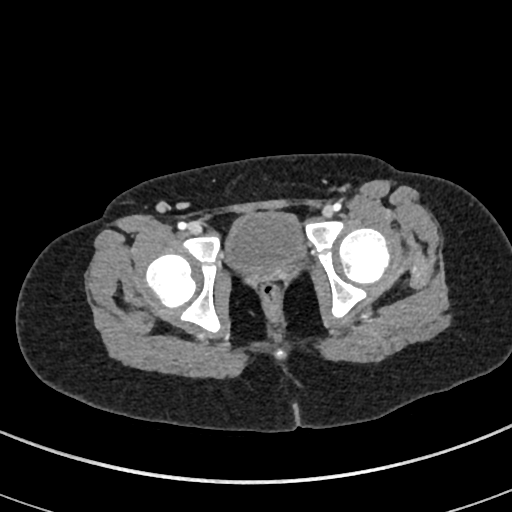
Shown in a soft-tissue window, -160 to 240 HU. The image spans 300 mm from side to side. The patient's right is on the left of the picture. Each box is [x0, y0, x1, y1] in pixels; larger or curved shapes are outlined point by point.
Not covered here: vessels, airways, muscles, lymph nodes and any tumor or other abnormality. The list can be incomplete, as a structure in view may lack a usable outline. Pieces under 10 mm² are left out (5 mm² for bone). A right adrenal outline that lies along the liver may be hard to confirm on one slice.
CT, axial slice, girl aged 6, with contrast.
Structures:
- Urinary bladder: outline 253,212 281,212 295,215 305,240 305,257 293,265 273,271 240,273 232,268 225,258 226,237 239,216
- Rectum: [260, 282, 280, 326]
- Right femoral head: [146, 254, 195, 306]
- Left femoral head: [339, 228, 389, 283]
- Other bones: outline 204,265 213,265 216,269 213,279 212,301 215,314 219,322 219,328 214,332 207,330 192,321 183,320 181,318 181,315 193,303 203,290 204,275 202,267; [184, 237, 219, 262]; [276, 352, 281, 356]; [306, 222, 342, 251]; outline 328,252 331,253 332,266 336,275 342,281 365,292 365,296 356,302 345,314 340,317 337,317 332,313 332,287 327,272 319,258 320,254 326,254
- Skin surface: outline 329,152 373,156 402,170 449,180 468,191 490,212 510,236 511,242 510,359 485,375 366,423 333,430 298,429 280,434 194,429 114,415 62,395 45,384 30,368 16,333 18,295 36,258 57,237 97,217 126,190 158,176 261,156